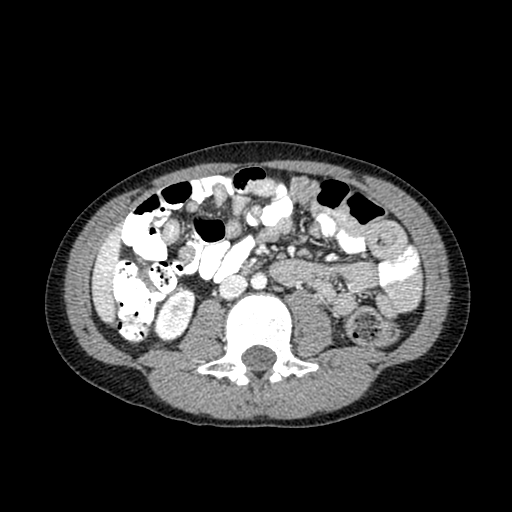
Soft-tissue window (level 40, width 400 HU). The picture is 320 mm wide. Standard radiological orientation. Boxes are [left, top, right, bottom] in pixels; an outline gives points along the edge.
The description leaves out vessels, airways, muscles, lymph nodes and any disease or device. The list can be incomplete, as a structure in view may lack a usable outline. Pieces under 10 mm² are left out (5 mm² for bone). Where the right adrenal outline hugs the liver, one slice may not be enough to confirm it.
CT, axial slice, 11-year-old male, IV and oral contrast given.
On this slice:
[{"structure": "liver", "location": ["outline 120,221 122,221 123,224 112,285 113,321 111,324 108,324 100,317 96,309 92,290 93,275 100,250 111,231"]},
{"structure": "small intestine", "location": ["outline 249,164 264,166 288,189 296,175 339,178 386,208 405,229 419,253 423,275 420,304 395,320 388,319 374,302 380,291 378,285 356,293 360,303 345,316 337,318 332,316 328,306 311,287 304,284 286,286 274,280 269,266 280,259 299,258 338,264 378,263 368,251 355,255 340,251 338,241 330,235 321,238 310,236 307,227 312,221 311,214 293,204 289,234 282,235 275,242 263,241 253,246 238,272 217,284 211,279 200,279 196,271 186,273 187,265 176,257 185,242 182,237 166,246 165,259 144,257 123,241 123,225 127,216 152,192 176,182 218,175"]},
{"structure": "large intestine", "location": ["outline 123,245 131,248 137,256 152,263 178,259 185,266 183,275 176,276 177,284 174,290 155,305 149,332 141,341 126,339 118,332 116,325 117,303 113,285", "[345, 306, 399, 347]"]},
{"structure": "right kidney", "location": ["[156, 290, 194, 339]"]},
{"structure": "bones", "location": ["outline 255,295 272,296 285,306 291,320 290,351 296,359 316,364 318,367 314,371 300,376 290,373 277,381 271,381 277,356 271,348 262,344 248,347 241,355 242,363 246,367 244,375 248,380 245,384 239,385 226,375 218,377 197,370 226,354 228,315 238,302"]},
{"structure": "skin surface", "location": ["outline 248,140 304,144 369,162 408,183 443,217 465,262 469,280 469,313 455,350 421,385 374,409 326,425 303,428 218,427 171,419 122,401 86,381 61,356 48,330 44,297 54,256 73,222 104,192 140,170 209,146"]}]